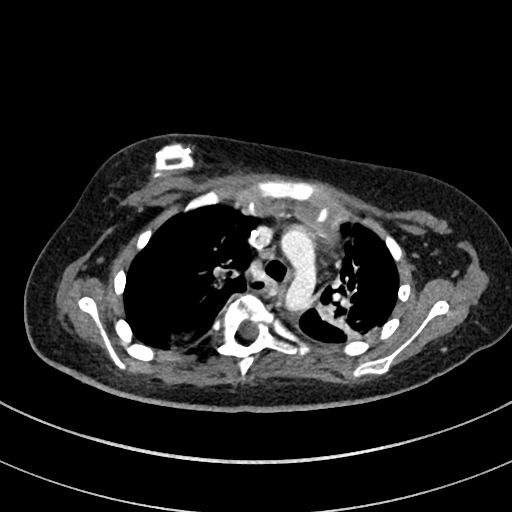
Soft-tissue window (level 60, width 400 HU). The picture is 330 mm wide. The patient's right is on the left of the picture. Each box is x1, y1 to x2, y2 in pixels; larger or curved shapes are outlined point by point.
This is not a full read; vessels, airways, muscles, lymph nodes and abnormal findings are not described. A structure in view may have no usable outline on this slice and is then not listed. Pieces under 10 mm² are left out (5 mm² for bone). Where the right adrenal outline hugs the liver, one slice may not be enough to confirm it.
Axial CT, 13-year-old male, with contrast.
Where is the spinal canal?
At x1=240 y1=321 x2=258 y2=339.
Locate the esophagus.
At x1=247 y1=278 x2=269 y2=293.
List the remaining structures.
Right lung: outline [207, 206, 225, 206, 257, 220, 245, 241, 249, 250, 247, 266, 244, 269, 231, 267, 231, 258, 221, 261, 211, 270, 212, 279, 208, 284, 213, 290, 220, 290, 228, 280, 242, 277, 245, 288, 227, 297, 203, 332, 195, 327, 171, 324, 162, 329, 167, 346, 155, 347, 141, 340, 128, 321, 124, 305, 128, 272, 135, 258, 165, 223, 178, 215]
Left lung: outline [310, 309, 315, 310, 322, 320, 338, 328, 343, 333, 344, 339, 340, 342, 325, 342, 314, 339, 307, 335, 300, 328, 299, 321, 301, 316]; outline [346, 223, 360, 224, 376, 234, 385, 244, 398, 273, 397, 296, 391, 313, 382, 324, 367, 331, 354, 329, 348, 323, 351, 294, 347, 290, 345, 293, 340, 290, 345, 284, 340, 276, 345, 240, 341, 227]
Bones: outline [83, 297, 89, 297, 95, 303, 101, 328, 105, 333, 114, 353, 124, 365, 122, 368, 116, 364, 111, 356, 101, 330, 96, 321, 88, 312, 84, 311, 79, 306, 78, 302]; x1=114 y1=271 x2=125 y2=294; x1=116 y1=320 x2=131 y2=342; x1=127 y1=344 x2=152 y2=360; x1=137 y1=231 x2=150 y2=247; x1=186 y1=192 x2=217 y2=209; outline [246, 295, 255, 297, 272, 316, 272, 320, 268, 322, 244, 318, 238, 324, 233, 334, 234, 341, 244, 347, 251, 345, 259, 335, 259, 324, 262, 324, 267, 328, 267, 332, 274, 340, 288, 344, 296, 351, 295, 353, 285, 353, 272, 347, 263, 347, 259, 351, 252, 352, 247, 356, 252, 358, 252, 361, 243, 374, 240, 363, 244, 358, 220, 353, 218, 348, 226, 342, 225, 317, 229, 307, 242, 296]; x1=260 y1=183 x2=313 y2=199; x1=274 y1=322 x2=294 y2=339; x1=318 y1=209 x2=326 y2=221; x1=345 y1=341 x2=368 y2=355; outline [438, 301, 444, 301, 448, 305, 448, 310, 443, 314, 438, 314, 431, 318, 421, 330, 394, 356, 384, 372, 368, 372, 361, 373, 358, 375, 354, 374, 354, 372, 361, 365, 367, 362, 373, 362, 376, 360, 383, 359, 391, 355, 401, 347, 414, 335, 428, 316, 433, 306]; x1=381 y1=319 x2=398 y2=339; x1=386 y1=237 x2=401 y2=259; x1=398 y1=284 x2=410 y2=301
Skin surface: outline [169, 133, 225, 136, 393, 166, 427, 174, 457, 188, 480, 206, 510, 240, 510, 333, 416, 389, 370, 403, 314, 411, 217, 413, 159, 407, 105, 393, 56, 371, 37, 355, 26, 333, 24, 294, 30, 272, 44, 246, 98, 169, 124, 147]